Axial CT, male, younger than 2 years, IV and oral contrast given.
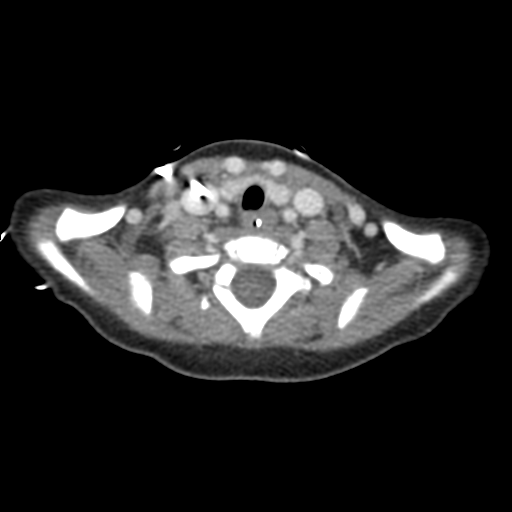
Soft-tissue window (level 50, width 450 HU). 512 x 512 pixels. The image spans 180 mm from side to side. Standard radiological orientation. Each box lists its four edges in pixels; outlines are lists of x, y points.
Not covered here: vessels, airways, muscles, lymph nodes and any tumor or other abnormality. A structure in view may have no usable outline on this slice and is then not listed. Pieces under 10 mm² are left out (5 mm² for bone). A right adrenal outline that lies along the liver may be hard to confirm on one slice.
Outlined structures:
- Spinal canal: left=231, top=267, right=276, bottom=308
- Esophagus: left=244, top=209, right=276, bottom=231
- Bones: outline (46, 241) (50, 241) (54, 245) (58, 252) (83, 280) (87, 289) (57, 269) (45, 256) (40, 249) (39, 245) (40, 243); left=56, top=206, right=124, bottom=240; left=130, top=272, right=152, bottom=314; left=170, top=254, right=219, bottom=274; outline (226, 263) (231, 264) (236, 269) (228, 288) (234, 297) (246, 308) (259, 308) (272, 296) (276, 289) (274, 270) (281, 267) (308, 280) (310, 287) (306, 290) (300, 289) (294, 292) (266, 321) (260, 334) (252, 336) (243, 329) (213, 291) (215, 275); left=224, top=236, right=287, bottom=264; left=304, top=264, right=332, bottom=284; left=338, top=288, right=367, bottom=328; outline (386, 222) (393, 223) (402, 229) (417, 235) (437, 234) (443, 244) (443, 257) (436, 262) (431, 262) (427, 259) (402, 251) (389, 240) (384, 229) (384, 224); left=422, top=272, right=454, bottom=299
- Skin surface: outline (243, 136) (268, 138) (286, 148) (297, 149) (374, 198) (399, 210) (471, 222) (483, 233) (488, 247) (485, 268) (476, 287) (450, 315) (425, 335) (342, 373) (296, 383) (203, 379) (168, 369) (106, 340) (42, 284) (10, 240) (7, 227) (11, 211) (29, 192) (43, 188) (86, 192) (114, 190) (195, 149)